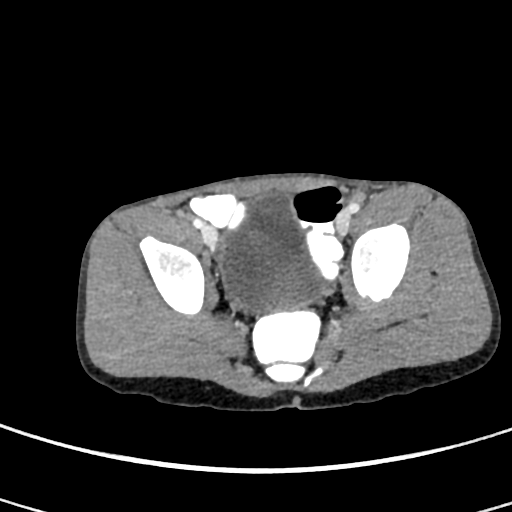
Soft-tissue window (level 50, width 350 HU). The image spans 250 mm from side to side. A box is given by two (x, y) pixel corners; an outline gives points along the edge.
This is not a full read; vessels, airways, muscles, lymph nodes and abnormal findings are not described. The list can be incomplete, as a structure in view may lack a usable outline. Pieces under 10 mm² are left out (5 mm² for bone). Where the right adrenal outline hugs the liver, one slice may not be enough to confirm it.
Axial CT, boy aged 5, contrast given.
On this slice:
Small bowel: (189, 193)-(247, 229); area 3.6 cm²
Large bowel: outline (325, 185) (335, 185) (343, 195) (343, 207) (337, 216) (334, 228) (345, 254) (339, 263) (339, 273) (335, 281) (330, 280) (316, 265) (308, 246) (305, 229) (299, 222) (292, 206) (292, 199) (298, 192); area 7.8 cm²
Bladder: outline (271, 191) (290, 197) (293, 214) (303, 230) (311, 258) (331, 283) (331, 290) (292, 309) (252, 312) (239, 307) (228, 297) (220, 272) (219, 247) (225, 234) (240, 221) (249, 201); area 22.1 cm²
Rectum: outline (299, 308) (315, 310) (320, 319) (320, 333) (311, 357) (302, 363) (283, 361) (270, 364) (260, 363) (252, 342) (252, 331) (256, 321) (264, 314); area 7.8 cm²
Bone: outline (148, 236) (183, 248) (199, 262) (204, 278) (204, 291) (201, 307) (194, 314) (174, 309) (158, 290) (139, 245); (266, 364)-(304, 381); (304, 368)-(321, 385); outline (394, 223) (405, 229) (409, 241) (405, 269) (390, 295) (374, 301) (368, 295) (362, 296) (355, 286) (351, 267) (353, 249) (357, 240) (369, 230)
Body surface (skin): outline (274, 172) (303, 172) (372, 181) (405, 180) (428, 186) (452, 200) (471, 225) (499, 307) (499, 338) (486, 363) (468, 375) (434, 387) (369, 403) (313, 411) (291, 408) (281, 411) (222, 411) (182, 407) (120, 393) (93, 379) (84, 368) (76, 347) (76, 296) (82, 256) (96, 227) (111, 212) (137, 200) (218, 180)